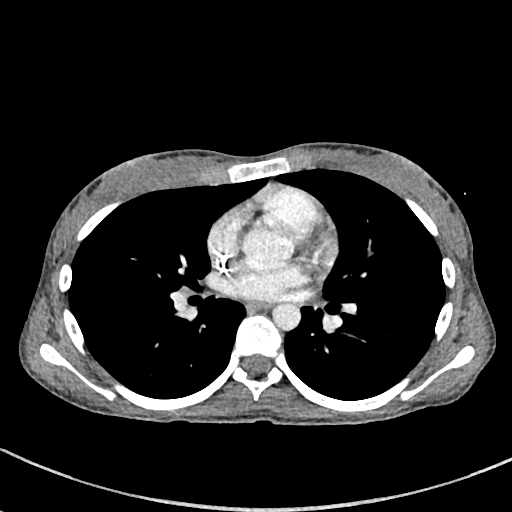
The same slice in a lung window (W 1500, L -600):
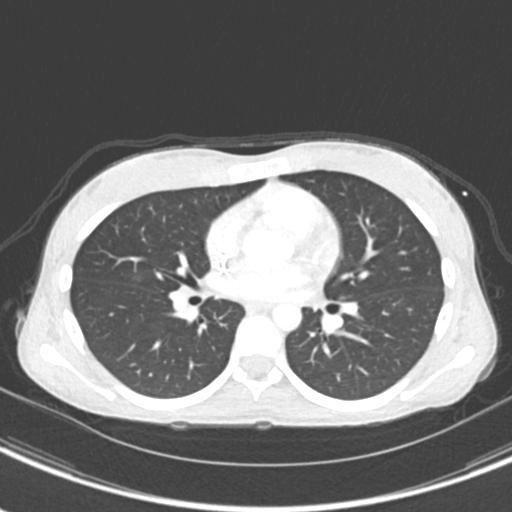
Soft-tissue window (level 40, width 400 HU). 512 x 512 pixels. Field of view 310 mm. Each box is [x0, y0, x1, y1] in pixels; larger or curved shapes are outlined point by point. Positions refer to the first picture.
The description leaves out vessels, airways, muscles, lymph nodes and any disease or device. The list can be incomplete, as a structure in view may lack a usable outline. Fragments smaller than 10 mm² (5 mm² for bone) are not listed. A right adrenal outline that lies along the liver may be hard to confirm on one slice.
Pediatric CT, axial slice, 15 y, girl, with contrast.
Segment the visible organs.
Right breast: outline 162,155 213,155 220,156 225,161 190,179 150,185 100,207 85,219 59,257 53,260 52,247 60,218 82,190 121,164 141,157
Right lung: outline 253,180 263,180 264,183 228,207 209,226 205,238 209,269 195,278 200,289 197,291 183,283 169,293 173,314 188,322 198,316 198,306 189,302 191,296 202,300 210,296 216,300 224,298 243,307 245,314 237,324 225,368 204,387 180,397 151,397 131,389 92,354 72,312 72,263 80,245 109,214 139,196 159,190 223,186 with a hole 179,251 188,262 185,276 176,271 180,265
Heart: outline 272,183 296,188 312,196 327,212 336,235 337,250 327,275 308,297 293,303 234,297 222,292 213,278 208,245 210,231 227,212
Spinal canal: [243, 355, 269, 376]
Esophagus: [250, 303, 269, 312]
Left lung: outline 318,169 362,176 392,192 431,235 441,256 445,295 428,347 397,382 376,395 362,399 339,399 313,389 290,368 286,359 284,339 299,325 305,306 322,312 321,328 327,334 343,334 366,341 339,330 344,322 342,313 358,314 358,305 354,301 340,301 336,313 326,310 330,302 324,296 324,284 340,254 336,223 315,195 279,179 283,174 with a hole 369,237 372,240 374,253 367,258 365,254
Left breast: outline 326,149 365,155 388,152 408,160 423,170 443,190 461,216 467,233 467,256 461,260 455,255 435,220 407,190 389,179 325,161 317,156 316,152
Bones: outline 43,344 48,344 51,346 80,375 95,386 112,392 114,394 114,397 112,399 109,399 103,394 96,391 69,368 63,365 53,364 45,360 40,354 40,347; [59, 265, 71, 291]; outline 65,310 67,310 73,316 81,332 83,339 81,346 83,352 76,347 67,332 63,319 63,314; outline 112,204 116,205 83,238 78,239 78,234 84,224 102,208; outline 253,316 263,316 269,320 280,337 280,343 274,356 261,353 238,356 236,366 246,373 248,380 265,382 273,368 281,373 279,379 263,389 256,400 251,390 233,377 233,372 205,399 173,410 144,408 124,397 116,389 116,386 121,386 140,396 157,400 183,398 204,389 227,368 236,348 238,329 246,318; [228, 158, 289, 181]; outline 280,354 283,355 285,363 289,369 305,385 319,394 336,400 365,400 386,392 406,379 407,383 397,394 379,407 370,410 359,411 335,410 313,402 298,390 276,363 276,358; outline 466,346 471,346 474,350 474,354 467,363 458,367 447,369 438,374 428,384 411,397 407,399 403,399 401,397 401,394 403,392 414,390 430,376 447,365; outline 407,200 414,202 431,219 437,230 437,233 435,235 429,231 416,215 408,204; outline 448,303 452,305 452,314 448,326 442,336 438,339 435,330 436,323 442,308; [442, 258, 455, 287]
Skin surface: outline 308,142 347,142 395,152 421,167 458,206 471,235 475,275 495,334 490,359 460,397 398,417 351,425 159,422 83,409 53,394 27,372 20,359 19,338 38,284 48,240 64,209 93,179 121,162 155,152 194,148 256,156